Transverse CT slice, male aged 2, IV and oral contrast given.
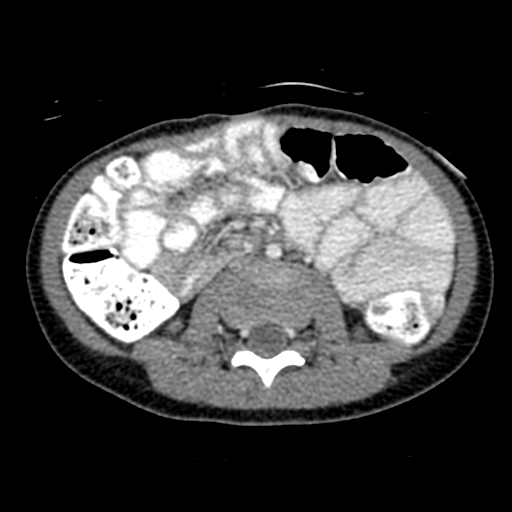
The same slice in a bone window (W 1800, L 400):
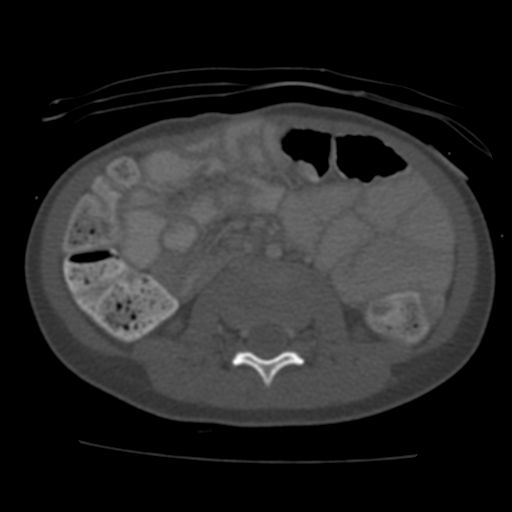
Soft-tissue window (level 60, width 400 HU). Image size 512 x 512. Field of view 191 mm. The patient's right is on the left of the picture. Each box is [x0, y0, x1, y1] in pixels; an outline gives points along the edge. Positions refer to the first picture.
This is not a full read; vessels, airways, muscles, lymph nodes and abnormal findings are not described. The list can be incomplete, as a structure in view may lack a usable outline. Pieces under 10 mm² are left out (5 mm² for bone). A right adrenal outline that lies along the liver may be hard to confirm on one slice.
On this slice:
| Organ or tissue | Where |
|---|---|
| Large intestine | outline 123,155 134,157 141,169 141,178 136,186 121,196 117,205 116,214 122,228 119,241 121,255 135,268 147,270 178,302 173,313 131,342 111,336 75,302 64,281 61,255 64,230 74,205 95,177 113,159; outline 291,124 310,125 334,132 373,132 392,144 408,160 411,170 369,185 347,181 335,172 323,182 309,184 284,158 277,144 278,133; outline 400,290 419,290 444,295 444,307 437,322 422,338 412,343 397,341 375,332 366,323 363,315 363,306 367,301 |
| Small intestine | outline 243,118 265,119 281,125 275,134 277,151 308,187 334,180 369,187 417,171 445,205 455,228 456,244 449,287 442,291 400,287 369,297 359,306 347,305 341,300 329,275 317,269 305,256 286,247 282,223 271,213 233,215 218,223 217,233 226,248 225,261 184,303 148,268 129,263 120,246 123,226 118,209 121,199 142,181 139,156 196,140 |
| Right kidney | [167, 319, 183, 334] |
| Left kidney | [354, 325, 367, 340] |
| Bones | outline 244,350 250,351 264,359 272,358 286,350 292,350 297,352 303,358 304,362 301,365 290,364 284,366 275,374 269,386 266,386 259,374 251,366 245,364 234,366 232,364 231,360 234,355 238,351 |
| Skin surface | outline 280,103 311,104 359,114 429,145 463,175 485,221 493,255 491,307 481,338 471,355 444,381 395,407 356,419 307,425 243,426 171,419 127,403 77,375 61,361 44,337 32,308 26,281 30,233 51,188 86,155 148,124 181,116 246,111 |